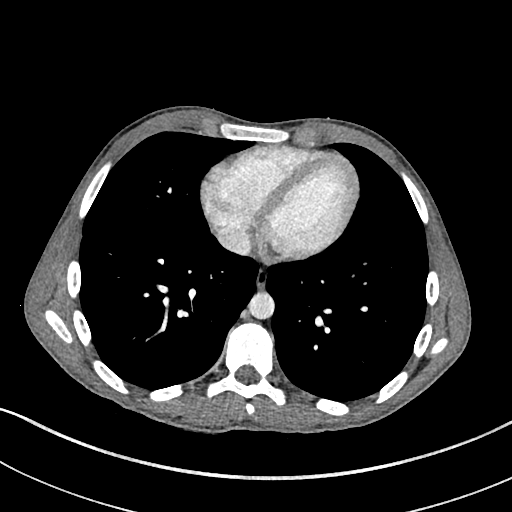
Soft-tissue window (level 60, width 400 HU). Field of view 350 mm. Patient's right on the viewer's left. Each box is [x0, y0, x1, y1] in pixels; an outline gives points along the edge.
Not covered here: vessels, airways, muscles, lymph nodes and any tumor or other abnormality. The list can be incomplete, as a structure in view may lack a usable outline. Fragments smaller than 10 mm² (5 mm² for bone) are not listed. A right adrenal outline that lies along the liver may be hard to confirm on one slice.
Axial CT, boy aged 16, with contrast.
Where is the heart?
Outline 265,143 331,148 343,155 357,174 359,198 346,226 329,245 304,259 263,264 249,255 235,253 222,246 202,209 200,187 208,171 231,154.
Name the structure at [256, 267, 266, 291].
Esophagus.
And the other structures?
- Right lung: outline 161,132 182,132 248,144 238,151 224,153 212,164 199,180 197,193 210,234 223,249 250,258 257,265 257,274 253,293 225,334 223,346 213,363 196,377 152,389 123,379 98,353 80,301 80,245 86,216 110,171 134,147 with a hole 156,283 170,288 168,325 164,332 146,342 145,339 161,325 163,317 163,294 155,288 with a hole 191,287 196,289 192,300 193,312 187,296 with a hole 178,307 190,316 179,318 175,314
- Spinal canal: [236, 365, 257, 383]
- Left lung: outline 337,144 365,148 401,179 423,226 427,250 425,312 409,357 401,369 376,391 345,401 311,393 288,378 278,360 272,330 276,303 266,288 271,266 307,260 321,254 345,232 356,214 361,199 360,179 351,161 336,148 with a hole 325,307 330,307 332,312 325,314 322,311 with a hole 318,314 330,328 328,334 313,323
- Bones: outline 48,310 54,312 63,322 71,336 70,342 65,341 50,325 45,315; [67, 261, 80, 297]; [73, 311, 90, 345]; outline 107,164 109,164 109,168 97,193 85,214 83,216 80,216 80,206 88,186 96,174; outline 96,361 99,361 105,365 122,381 123,386 127,391 126,393 123,393 113,388 99,376 94,368 94,362; [150, 385, 181, 401]; outline 243,324 261,326 271,339 271,369 264,378 273,388 282,392 284,402 281,405 278,405 264,393 245,397 231,390 224,390 208,396 209,386 219,382 230,373 226,365 229,335 with a hole 244,363 253,365 262,376 258,384 246,386 234,378 233,373; [221, 124, 287, 141]; [246, 404, 254, 413]; [317, 399, 348, 415]; outline 402,372 405,372 407,375 406,380 402,386 387,399 378,402 377,400 381,389; outline 403,174 415,186 425,204 428,216 426,222 423,221 418,212 412,196 404,181; [414, 324, 431, 356]; [426, 272, 438, 304]; [432, 338, 446, 353]
- Skin surface: outline 174,106 211,108 252,122 332,118 367,128 389,142 429,192 461,269 471,323 467,342 454,362 426,389 390,414 358,427 321,433 248,430 201,433 179,429 129,411 93,393 69,375 40,344 28,325 24,300 30,278 68,202 103,148 136,120